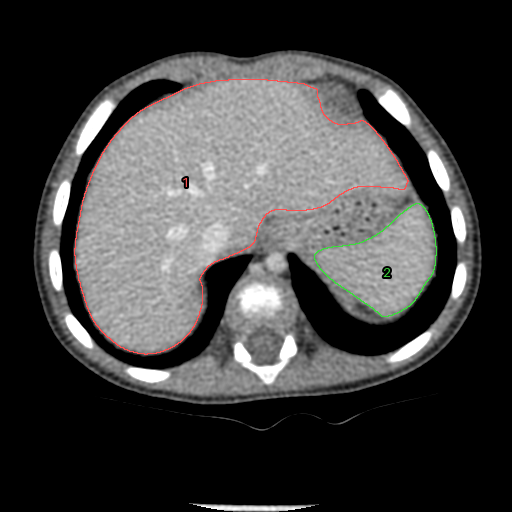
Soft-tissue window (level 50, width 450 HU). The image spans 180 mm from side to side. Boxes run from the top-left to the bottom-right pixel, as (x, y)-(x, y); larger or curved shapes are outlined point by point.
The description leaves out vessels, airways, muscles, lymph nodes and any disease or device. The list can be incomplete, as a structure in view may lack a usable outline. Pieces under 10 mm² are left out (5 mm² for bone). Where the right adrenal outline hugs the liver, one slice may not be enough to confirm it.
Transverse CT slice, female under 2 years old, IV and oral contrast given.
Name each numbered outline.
1: liver
2: spleen
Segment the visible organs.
| Structure | Location |
|---|---|
| Right lung | outline (156, 80) (173, 82) (177, 86) (171, 91) (162, 91) (156, 94) (129, 115) (105, 142) (83, 180) (73, 224) (71, 270) (81, 307) (92, 332) (74, 314) (64, 285) (61, 254) (62, 231) (72, 186) (84, 154) (120, 103) (143, 84); outline (242, 256) (247, 257) (247, 262) (229, 289) (219, 320) (206, 344) (192, 355) (183, 357) (178, 361) (162, 364) (158, 360) (160, 357) (178, 350) (204, 323) (210, 307) (209, 273) (212, 268) (222, 262) |
| Liver | outline (228, 79) (297, 82) (316, 88) (323, 113) (338, 124) (360, 120) (368, 123) (387, 145) (408, 181) (404, 189) (354, 187) (313, 209) (270, 211) (259, 224) (255, 240) (249, 247) (215, 261) (203, 272) (199, 279) (202, 285) (199, 315) (180, 342) (156, 353) (129, 351) (113, 342) (95, 324) (78, 280) (74, 248) (86, 187) (110, 140) (137, 112) (184, 88) |
| Spinal canal | (247, 329)-(281, 360) |
| Stomach | outline (380, 190) (405, 193) (409, 201) (400, 212) (370, 234) (323, 245) (303, 255) (287, 245) (288, 231) (296, 220) (323, 210) (353, 194) |
| Left lung | outline (363, 90) (407, 131) (423, 153) (441, 192) (455, 241) (451, 285) (438, 313) (422, 331) (381, 353) (350, 351) (324, 338) (300, 303) (290, 267) (290, 258) (294, 256) (321, 283) (345, 315) (360, 324) (378, 328) (397, 324) (405, 318) (430, 291) (438, 277) (440, 233) (430, 206) (388, 137) (366, 116) (359, 96) |
| Spleen | outline (415, 203) (425, 208) (432, 223) (436, 246) (434, 269) (409, 306) (392, 315) (381, 316) (330, 279) (317, 265) (314, 254) (323, 248) (354, 244) (370, 238) |
| Bones | (49, 251)-(61, 289); (53, 181)-(69, 224); (65, 314)-(92, 347); (76, 101)-(112, 153); (128, 368)-(168, 382); outline (287, 336) (291, 336) (294, 341) (296, 349) (295, 353) (287, 359) (286, 363) (270, 383) (266, 383) (254, 371) (245, 367) (240, 361) (237, 361) (235, 358) (234, 347) (237, 343) (240, 343) (249, 354) (250, 362) (255, 366) (262, 367) (273, 366) (278, 364) (282, 361) (280, 358) (280, 351); (240, 286)-(278, 310); (379, 90)-(409, 124); (390, 332)-(430, 361); (428, 151)-(449, 190); (452, 207)-(465, 241); (453, 264)-(466, 297) |
| Skin surface | outline (279, 50) (326, 54) (380, 74) (412, 100) (439, 135) (461, 172) (477, 220) (480, 268) (469, 310) (451, 338) (429, 359) (398, 377) (357, 391) (209, 405) (157, 398) (116, 385) (91, 370) (64, 346) (48, 320) (40, 296) (34, 263) (35, 227) (41, 197) (54, 163) (76, 123) (95, 98) (135, 72) (185, 52) (251, 55) |